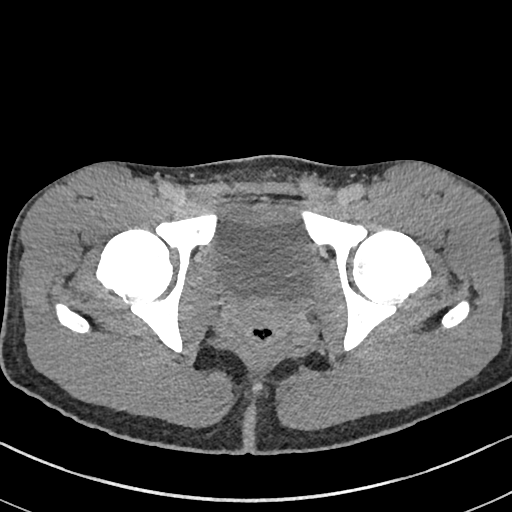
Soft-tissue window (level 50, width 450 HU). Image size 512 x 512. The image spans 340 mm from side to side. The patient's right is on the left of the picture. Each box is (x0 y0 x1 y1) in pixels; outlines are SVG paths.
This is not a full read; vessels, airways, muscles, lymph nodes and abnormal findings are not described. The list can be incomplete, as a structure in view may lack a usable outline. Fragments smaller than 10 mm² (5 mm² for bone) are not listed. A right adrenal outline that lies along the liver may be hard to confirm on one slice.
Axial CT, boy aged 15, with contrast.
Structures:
Urinary bladder: outline M282 207L300 213L313 246L317 276L310 296L301 305L243 301L232 297L223 288L213 264L220 215L230 208L258 212Z; about 38.2 cm² on this slice
Rectum: (242 320 278 351); about 4.3 cm² on this slice
Right femoral head: outline M58 304L66 306L69 310L80 316L86 322L88 326L87 330L84 332H79L63 324L58 318Z; outline M130 230L145 231L159 238L167 248L172 267L171 278L165 289L144 303H127L112 288L105 287L97 277L102 253L108 242L118 234Z; about 21.0 cm² on this slice
Left proximal femur: outline M385 231H395L409 237L421 250L431 273L425 283L396 304H383L372 300L359 288L353 277L354 259L359 247L369 237Z; (443 302 468 326); about 20.6 cm² on this slice
Other bones: outline M205 214H213L216 217L215 229L208 243L198 244L190 251L184 284L178 301L177 321L182 349L177 352L168 347L130 307L133 304H144L154 299H164L177 281L179 252L156 233V227L162 222Z; outline M304 211L360 225L367 231L366 238L349 249L345 264L348 285L367 300L396 307L390 316L376 325L355 347L349 350H346L343 345L347 329V306L339 278L336 251L328 243L319 245L312 239L302 215Z
Outer skin contour: outline M265 154L293 156L336 166L417 160L453 172L490 194L510 220L511 228V382L401 431L347 447L283 455H207L133 443L92 429L31 397L1 375V306L6 290L8 243L18 214L36 193L66 174L98 162H132L153 167L193 166Z